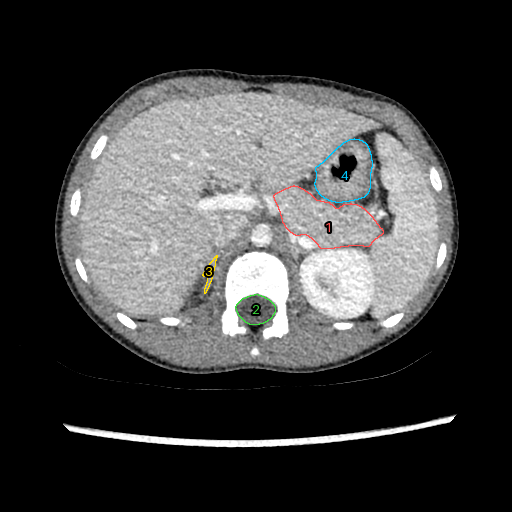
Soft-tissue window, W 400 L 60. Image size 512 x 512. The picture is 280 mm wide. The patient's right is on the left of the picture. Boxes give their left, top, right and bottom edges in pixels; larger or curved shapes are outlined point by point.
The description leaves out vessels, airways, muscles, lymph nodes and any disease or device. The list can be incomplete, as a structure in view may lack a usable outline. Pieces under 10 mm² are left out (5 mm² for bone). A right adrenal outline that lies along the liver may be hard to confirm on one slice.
CT, axial slice, 10-year-old female, IV contrast given.
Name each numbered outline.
1: pancreas
2: spinal canal
3: right adrenal gland
4: stomach
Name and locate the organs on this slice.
[{"structure": "liver", "location": ["outline (236, 91) (260, 92) (335, 106) (374, 120) (379, 126) (347, 138) (303, 177) (288, 185) (271, 187) (247, 179) (213, 177) (195, 204) (197, 211) (248, 209) (255, 217) (236, 238) (212, 255) (179, 310) (148, 317) (124, 313) (96, 289) (80, 252) (81, 210) (98, 160) (117, 133) (146, 108) (178, 98)"], "area": "105.8 cm²"},
{"structure": "right adrenal gland", "location": ["left=202, top=255, right=217, bottom=293"]},
{"structure": "spinal canal", "location": ["outline (254, 294) (264, 296) (269, 299) (275, 306) (275, 312) (272, 317) (267, 321) (259, 324) (249, 324) (245, 322) (238, 315) (235, 308) (236, 304) (242, 298)"]},
{"structure": "pancreas", "location": ["outline (293, 185) (304, 189) (317, 200) (329, 202) (336, 208) (350, 203) (361, 206) (382, 228) (383, 233) (369, 246) (349, 245) (334, 248) (320, 248) (307, 235) (293, 234) (282, 222) (273, 197) (275, 193)"], "area": "12.7 cm²"},
{"structure": "left kidney", "location": ["outline (338, 248) (357, 248) (363, 251) (369, 262) (374, 284) (374, 295) (368, 308) (349, 319) (333, 319) (316, 311) (306, 298) (299, 279) (300, 265) (309, 253)"], "area": "13.4 cm²"},
{"structure": "stomach", "location": ["outline (354, 138) (365, 142) (371, 154) (372, 167) (369, 191) (364, 197) (354, 200) (342, 202) (328, 200) (321, 196) (315, 188) (315, 167) (343, 142)"], "area": "8.6 cm²"},
{"structure": "spleen", "location": ["outline (378, 130) (401, 142) (423, 171) (435, 205) (438, 240) (429, 272) (411, 300) (394, 313) (373, 317) (370, 308) (376, 286) (370, 249) (377, 239) (391, 232) (395, 221) (387, 200) (389, 192) (381, 178) (376, 142)"], "area": "24.7 cm²"},
{"structure": "bones", "location": ["left=70, top=190, right=80, bottom=215", "left=75, top=259, right=87, bottom=280", "left=91, top=136, right=107, bottom=158", "left=117, top=313, right=136, bottom=328", "left=161, top=317, right=179, bottom=325", "outline (251, 252) (264, 252) (274, 256) (286, 270) (288, 295) (285, 301) (285, 314) (288, 331) (281, 337) (265, 338) (263, 336) (263, 331) (272, 325) (278, 307) (270, 298) (256, 292) (244, 296) (235, 305) (237, 324) (245, 328) (245, 332) (231, 336) (222, 331) (228, 271) (236, 259)", "left=334, top=322, right=352, bottom=329", "left=382, top=313, right=403, bottom=327", "left=429, top=168, right=442, bottom=190", "left=436, top=243, right=446, bottom=267"]},
{"structure": "skin surface", "location": ["outline (198, 68) (246, 74) (309, 76) (341, 82) (395, 100) (420, 122) (439, 149) (451, 177) (457, 205) (458, 237) (453, 266) (443, 289) (427, 313) (409, 331) (361, 359) (324, 371) (240, 369) (198, 374) (166, 369) (143, 359) (114, 340) (87, 315) (64, 278) (56, 250) (56, 209) (70, 160) (99, 116) (130, 87) (165, 72)"]}]